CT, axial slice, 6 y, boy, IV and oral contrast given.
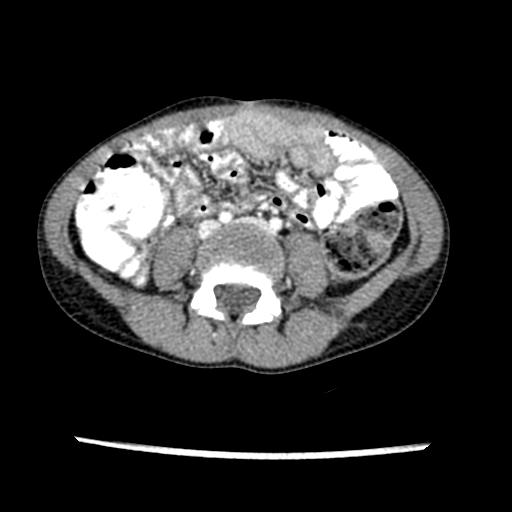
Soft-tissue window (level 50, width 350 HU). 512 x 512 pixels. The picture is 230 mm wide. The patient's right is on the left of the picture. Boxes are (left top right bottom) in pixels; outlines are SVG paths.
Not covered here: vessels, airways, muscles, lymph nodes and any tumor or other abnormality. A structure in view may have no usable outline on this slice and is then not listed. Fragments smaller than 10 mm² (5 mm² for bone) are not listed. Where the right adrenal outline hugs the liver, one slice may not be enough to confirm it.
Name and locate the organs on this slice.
Large intestine at outline M120 149L132 150L139 156L159 181L165 195L164 213L143 287L132 285L97 265L82 246L76 228V205L84 183L106 156Z; outline M392 198L400 201L403 216L390 255L379 266L358 279L343 282L333 278L322 259L321 236L349 219L364 206Z. The small intestine is at outline M238 111H252L286 120H309L351 134L385 166L397 185L398 194L369 201L323 231L298 225L266 199L248 214L224 208L211 218L180 220L166 231L163 227L168 210L166 188L142 156L128 144L160 130Z. Skeleton: outline M231 220L259 223L288 247L283 276L271 287L279 300L280 312L270 321L253 324L242 322L244 316L255 309L261 296L258 287L242 282L217 283L213 287L215 309L222 313V319L200 314L191 306L203 281L198 266L204 243L218 226Z. The outer skin contour is at outline M199 96L287 98L319 104L376 132L419 168L443 204L449 226V251L434 298L411 325L366 349L296 371L265 374L232 368L192 367L167 361L100 337L63 311L45 283L38 257V218L48 192L77 159L109 136L161 108Z.